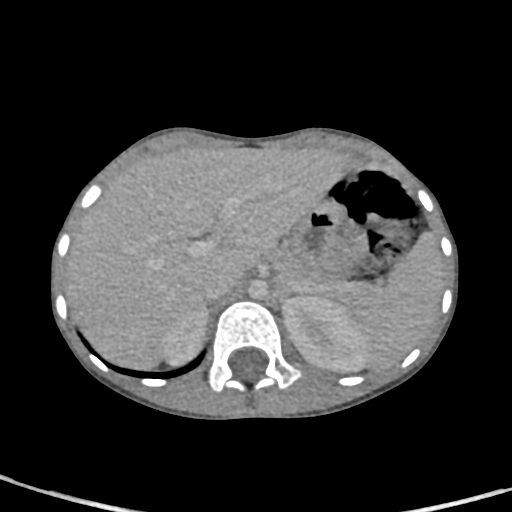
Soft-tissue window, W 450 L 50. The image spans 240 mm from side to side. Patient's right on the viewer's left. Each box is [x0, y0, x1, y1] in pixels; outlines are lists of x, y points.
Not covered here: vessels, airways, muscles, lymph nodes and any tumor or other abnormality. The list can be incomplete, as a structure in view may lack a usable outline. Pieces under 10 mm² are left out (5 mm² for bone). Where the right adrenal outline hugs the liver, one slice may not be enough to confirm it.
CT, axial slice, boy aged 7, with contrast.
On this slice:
| Label | Position |
|---|---|
| Liver | outline 194,148 311,149 351,156 364,165 336,179 255,259 237,284 216,297 194,303 179,315 163,335 157,364 148,369 126,367 101,353 72,314 67,291 72,240 84,217 120,175 156,156 |
| Right lung | outline 193,362 196,363 192,367 168,376 139,376 129,372 132,371 135,373 153,373 155,375 160,375 162,373 172,373 174,371 184,369 |
| Right kidney | [163, 307, 208, 366] |
| Spinal canal | [230, 347, 266, 378] |
| Pancreas | outline 277,249 284,249 288,251 303,264 315,271 339,275 342,276 344,280 339,284 325,286 315,286 295,281 281,272 268,257 268,254 270,252; outline 351,287 362,287 370,290 371,292 354,299 349,303 344,303 333,297 321,293 329,290 |
| Left adrenal gland | [279, 288, 294, 300] |
| Left kidney | outline 296,296 325,298 348,309 369,340 368,360 361,370 352,373 330,371 310,363 300,354 286,330 281,311 282,304 |
| Stomach | outline 320,202 327,202 342,213 338,231 353,248 356,255 355,265 348,271 334,273 316,269 297,257 290,247 289,235 293,225 309,209 |
| Large intestine | outline 363,168 379,168 383,171 383,174 363,196 363,209 368,219 379,228 402,231 410,235 410,243 403,256 379,273 370,271 363,265 366,252 366,237 363,229 328,198 328,191 339,179 |
| Small intestine | outline 345,218 356,225 363,234 364,254 360,265 358,265 357,263 357,253 355,248 341,234 340,231 342,222; [364, 174, 421, 234] |
| Spleen | outline 427,231 435,237 442,265 441,290 431,323 397,361 384,369 369,369 370,336 350,305 382,290 393,269 |
| Bones | [56, 296, 66, 317]; [58, 235, 69, 255]; [82, 185, 100, 207]; [90, 355, 107, 371]; [142, 379, 165, 386]; outline 240,302 257,304 273,318 279,334 281,355 300,374 287,386 281,388 275,378 271,384 256,388 261,380 269,377 266,374 269,357 259,347 243,345 232,350 227,359 231,371 231,376 227,380 238,382 243,389 225,384 219,391 212,387 210,370 214,361 218,323 228,308; [340, 377, 362, 385]; [402, 349, 419, 366]; [418, 191, 432, 210]; [441, 238, 451, 255]; [442, 290, 451, 312] |
| Skin surface | outline 175,127 236,136 268,136 306,128 331,128 367,138 393,156 433,195 457,251 455,308 443,338 429,359 409,378 371,399 346,409 308,417 201,419 175,415 135,401 94,376 70,348 54,318 50,294 54,244 76,197 104,166 145,136 |